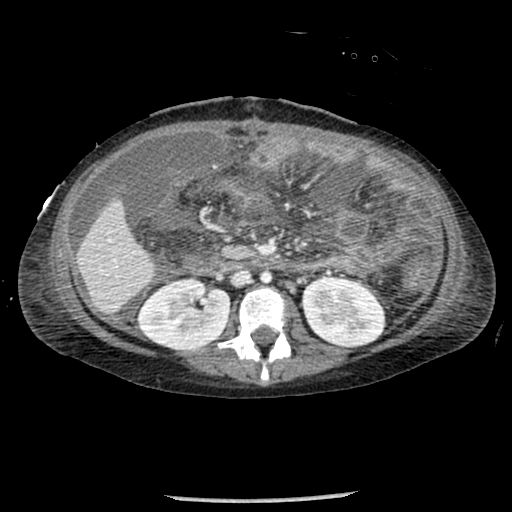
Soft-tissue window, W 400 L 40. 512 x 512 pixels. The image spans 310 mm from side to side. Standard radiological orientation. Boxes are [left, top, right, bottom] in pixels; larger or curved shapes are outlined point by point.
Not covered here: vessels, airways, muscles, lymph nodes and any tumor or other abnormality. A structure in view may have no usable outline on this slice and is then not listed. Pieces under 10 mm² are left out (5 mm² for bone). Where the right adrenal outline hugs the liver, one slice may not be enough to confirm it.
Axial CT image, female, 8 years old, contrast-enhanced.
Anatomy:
[{"structure": "liver", "location": ["outline 120,197 131,235 151,257 154,272 151,279 122,308 114,313 104,313 95,307 90,298 76,255 106,205"], "area": "20.4 cm²"},
{"structure": "pancreas", "location": ["[221, 244, 256, 259]"], "area": "1.5 cm²"},
{"structure": "duodenum", "location": ["[183, 254, 298, 270]"], "area": "4.7 cm²"},
{"structure": "right kidney", "location": ["outline 190,278 200,281 205,287 204,294 195,301 199,309 206,305 212,289 226,292 230,304 227,324 216,338 200,347 173,349 156,343 140,328 140,308 160,287"], "area": "18.0 cm²"},
{"structure": "left kidney", "location": ["outline 330,276 346,278 361,284 371,292 381,306 384,326 381,333 371,342 352,347 338,345 322,338 308,323 304,313 303,292 313,281"], "area": "16.5 cm²"},
{"structure": "bones", "location": ["outline 262,288 268,288 277,293 282,300 281,320 283,324 281,330 290,348 289,355 269,361 269,354 280,332 266,323 261,323 250,332 250,337 254,343 253,346 259,353 259,358 257,360 245,357 241,359 233,347 220,347 218,344 231,340 240,334 240,308 242,302 248,293", "[261, 367, 268, 380]"]},
{"structure": "skin surface", "location": ["outline 222,96 278,98 321,108 384,130 431,162 467,208 491,255 495,299 489,320 481,332 455,351 375,383 340,391 257,399 205,397 144,387 59,353 39,339 20,307 18,268 40,210 53,191 91,150 116,132 164,108"]}]